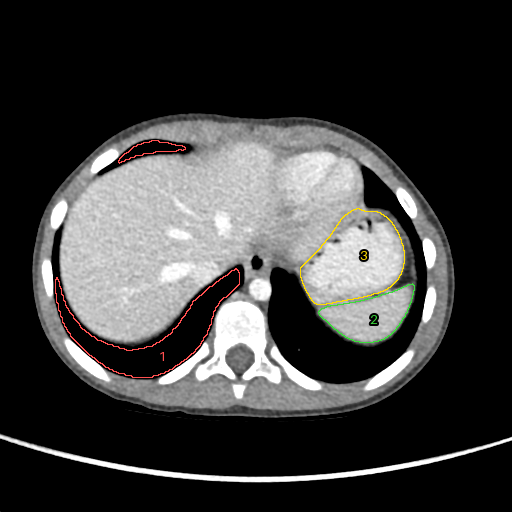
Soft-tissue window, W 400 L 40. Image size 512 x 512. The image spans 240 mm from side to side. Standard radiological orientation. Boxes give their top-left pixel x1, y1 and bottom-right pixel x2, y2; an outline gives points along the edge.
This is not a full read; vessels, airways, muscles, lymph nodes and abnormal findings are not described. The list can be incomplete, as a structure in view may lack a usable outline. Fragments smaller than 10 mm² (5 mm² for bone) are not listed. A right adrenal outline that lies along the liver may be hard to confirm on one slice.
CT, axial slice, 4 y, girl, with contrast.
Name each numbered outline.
1: right lung
2: spleen
3: stomach
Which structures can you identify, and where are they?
[{"structure": "spinal canal", "location": ["x1=228 y1=348 x2=251 y2=369"]},
{"structure": "right lung", "location": ["outline [235, 268, 239, 272, 239, 284, 215, 308, 207, 334, 200, 345, 172, 369, 152, 377, 132, 377, 118, 373, 89, 355, 70, 336, 56, 302, 57, 277, 65, 304, 83, 329, 98, 340, 120, 348, 143, 348, 169, 334, 192, 301]", "outline [151, 140, 158, 140, 160, 142, 168, 142, 176, 145, 182, 145, 185, 147, 185, 149, 179, 149, 176, 151, 156, 151, 153, 153, 144, 153, 142, 155, 136, 155, 134, 157, 126, 159, 119, 163, 118, 162, 119, 158, 133, 146]"]},
{"structure": "left lung", "location": ["outline [366, 170, 395, 197, 420, 244, 424, 264, 421, 314, 404, 349, 389, 364, 362, 379, 327, 381, 293, 365, 272, 334, 268, 314, 274, 291, 273, 272, 281, 271, 292, 281, 313, 318, 329, 336, 356, 350, 375, 350, 394, 340, 410, 317, 420, 285, 416, 252, 398, 216, 387, 207, 367, 203]"]},
{"structure": "heart", "location": ["outline [306, 152, 332, 152, 340, 158, 355, 161, 361, 172, 361, 191, 355, 202, 340, 213, 318, 222, 305, 222, 294, 218, 284, 207, 274, 180, 274, 170, 282, 159]"]},
{"structure": "esophagus", "location": ["outline [251, 251, 262, 251, 269, 255, 269, 273, 266, 277, 251, 277, 245, 273, 245, 259]"]},
{"structure": "liver", "location": ["outline [229, 142, 254, 143, 268, 148, 273, 155, 273, 187, 286, 213, 303, 224, 319, 224, 336, 217, 331, 229, 301, 261, 252, 243, 239, 261, 225, 269, 195, 262, 164, 265, 160, 270, 163, 284, 203, 282, 170, 323, 154, 335, 131, 342, 108, 339, 92, 330, 71, 306, 60, 268, 62, 233, 79, 198, 98, 178, 137, 159, 154, 155, 199, 155]"]},
{"structure": "spleen", "location": ["outline [412, 283, 414, 290, 405, 316, 390, 335, 378, 341, 359, 342, 349, 339, 334, 329, 318, 313, 321, 308, 326, 306, 371, 298]"]},
{"structure": "stomach", "location": ["outline [356, 208, 380, 212, 392, 222, 404, 250, 401, 274, 390, 287, 378, 293, 316, 304, 304, 288, 300, 267, 321, 246, 340, 219]"]},
{"structure": "skeleton", "location": ["x1=42 y1=260 x2=52 y2=296", "x1=50 y1=201 x2=67 y2=228", "outline [67, 339, 98, 364, 109, 379, 105, 380, 99, 378, 81, 366, 68, 351, 65, 344, 65, 341]", "x1=91 y1=149 x2=118 y2=173", "outline [204, 343, 207, 344, 207, 354, 196, 362, 186, 374, 170, 383, 163, 384, 159, 382, 159, 380, 163, 376, 171, 372, 192, 357, 202, 347]", "outline [230, 302, 247, 302, 261, 312, 266, 341, 263, 353, 268, 361, 279, 370, 280, 380, 277, 383, 263, 375, 255, 375, 247, 380, 243, 378, 244, 373, 255, 361, 253, 350, 243, 342, 230, 346, 224, 356, 226, 364, 233, 372, 233, 378, 222, 373, 212, 373, 201, 380, 196, 377, 198, 367, 205, 364, 214, 355, 216, 319, 221, 308]", "x1=233 y1=385 x2=244 y2=398", "outline [274, 346, 279, 354, 291, 366, 308, 378, 318, 383, 320, 386, 319, 389, 312, 390, 305, 388, 291, 379, 286, 373, 283, 366, 272, 356, 271, 350]", "outline [408, 351, 411, 351, 413, 353, 412, 356, 408, 363, 399, 372, 385, 383, 377, 387, 372, 389, 365, 388, 376, 375, 390, 366]", "x1=396 y1=188 x2=416 y2=217", "x1=423 y1=238 x2=436 y2=267", "x1=423 y1=287 x2=435 y2=321"]},
{"structure": "outer skin contour", "location": ["outline [178, 113, 325, 120, 365, 137, 399, 167, 437, 217, 449, 245, 454, 275, 453, 302, 445, 332, 431, 357, 412, 378, 371, 405, 334, 416, 286, 419, 202, 417, 157, 411, 116, 399, 88, 384, 64, 362, 46, 335, 34, 296, 34, 250, 44, 210, 67, 176, 108, 139, 140, 122]"]}]